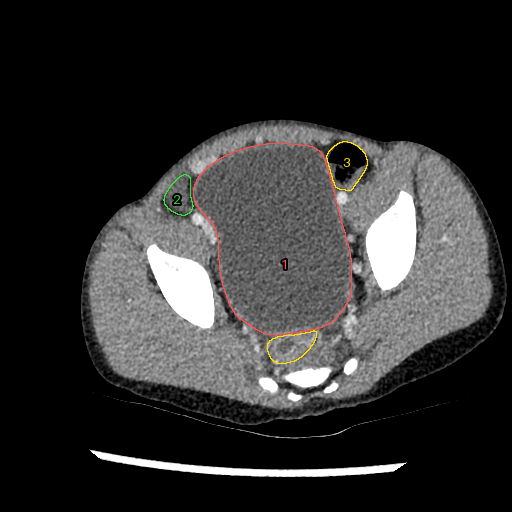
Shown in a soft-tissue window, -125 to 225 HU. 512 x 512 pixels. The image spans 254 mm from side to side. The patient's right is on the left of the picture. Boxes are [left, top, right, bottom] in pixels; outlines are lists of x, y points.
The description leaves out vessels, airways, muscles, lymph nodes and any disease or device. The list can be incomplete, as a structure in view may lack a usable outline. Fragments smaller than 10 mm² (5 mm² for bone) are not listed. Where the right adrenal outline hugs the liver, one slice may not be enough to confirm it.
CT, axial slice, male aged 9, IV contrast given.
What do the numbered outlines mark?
1: bladder
2: small bowel
3: large bowel
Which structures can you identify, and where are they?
- Small bowel: [163, 174, 193, 215]
- Bladder: outline 266,143 308,145 321,152 349,247 349,299 334,320 315,329 267,334 234,313 220,277 216,231 194,201 196,179 209,165 233,151
- Large bowel: [267, 330, 316, 363]; [326, 141, 367, 190]
- Bone: outline 152,244 168,254 190,259 205,270 212,288 214,302 214,319 208,328 202,328 183,318 168,303 148,261 147,249; [259, 378, 277, 392]; [285, 368, 329, 387]; [288, 393, 300, 401]; [324, 383, 337, 392]; [344, 359, 357, 374]; outline 401,191 411,196 415,210 414,258 404,278 395,286 383,290 373,275 366,250 366,235 373,222 395,203
- Body surface (skin): outline 274,119 313,122 376,140 414,142 452,161 481,199 503,258 509,292 496,327 467,354 434,373 373,401 302,419 239,425 146,399 113,385 99,373 90,357 81,320 84,268 97,235 118,210 142,195 177,160 205,139 234,126